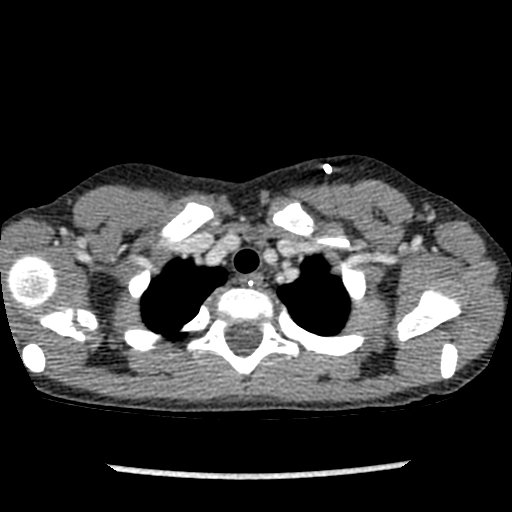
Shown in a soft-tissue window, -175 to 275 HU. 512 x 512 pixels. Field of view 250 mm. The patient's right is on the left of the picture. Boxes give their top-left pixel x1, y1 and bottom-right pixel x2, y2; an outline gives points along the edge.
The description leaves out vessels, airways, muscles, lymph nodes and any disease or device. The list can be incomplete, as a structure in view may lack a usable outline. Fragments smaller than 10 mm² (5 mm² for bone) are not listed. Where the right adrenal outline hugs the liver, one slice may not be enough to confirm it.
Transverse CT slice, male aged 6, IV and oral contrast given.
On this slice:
| Structure | Location |
|---|---|
| Right lung | outline [175, 260, 190, 262, 196, 268, 221, 268, 225, 273, 225, 280, 209, 292, 200, 303, 197, 312, 181, 325, 178, 330, 181, 335, 177, 338, 153, 331, 146, 324, 142, 314, 142, 297, 150, 283] |
| Spinal canal | x1=224 y1=320 x2=263 y2=356 |
| Esophagus | x1=239 y1=273 x2=263 y2=289 |
| Left lung | outline [314, 257, 322, 260, 326, 266, 325, 273, 340, 282, 347, 293, 345, 320, 339, 330, 330, 335, 321, 335, 299, 325, 278, 294, 281, 286, 292, 284, 302, 275, 302, 265, 306, 260] |
| Bones | x1=8 y1=256 x2=55 y2=306; x1=23 y1=343 x2=45 y2=371; outline [67, 309, 70, 309, 73, 312, 71, 317, 72, 326, 75, 328, 76, 331, 81, 332, 86, 337, 83, 341, 76, 340, 71, 336, 60, 335, 52, 329, 45, 327, 41, 323, 41, 318, 44, 316, 54, 312, 64, 313]; x1=76 y1=309 x2=97 y2=330; x1=125 y1=329 x2=156 y2=351; x1=128 y1=271 x2=150 y2=297; outline [189, 202, 207, 206, 213, 212, 213, 216, 206, 220, 182, 240, 178, 239, 170, 243, 169, 240, 171, 238, 168, 235, 164, 235, 163, 230, 168, 223, 185, 208]; x1=183 y1=306 x2=209 y2=330; outline [218, 319, 226, 324, 223, 328, 223, 336, 227, 346, 236, 356, 247, 357, 255, 351, 262, 341, 264, 325, 268, 323, 281, 338, 296, 344, 298, 352, 296, 355, 278, 352, 269, 353, 265, 355, 252, 370, 244, 373, 239, 372, 223, 356, 216, 352, 212, 352, 211, 350, 202, 350, 199, 352, 198, 349, 188, 349, 188, 345, 194, 340, 203, 337, 209, 331, 212, 324]; x1=218 y1=289 x2=271 y2=319; x1=273 y1=202 x2=312 y2=235; outline [284, 309, 288, 317, 297, 326, 307, 332, 321, 337, 355, 335, 362, 338, 361, 343, 355, 349, 339, 356, 317, 353, 313, 350, 308, 350, 299, 341, 288, 337, 280, 327, 278, 318]; x1=342 y1=269 x2=365 y2=300; outline [426, 291, 438, 293, 453, 300, 455, 303, 459, 304, 458, 308, 460, 312, 423, 333, 401, 341, 398, 337, 397, 325, 405, 315, 411, 312, 419, 304, 421, 296]; x1=440 y1=343 x2=457 y2=378 |
| Skin surface | outline [346, 154, 379, 160, 453, 202, 476, 219, 510, 255, 510, 301, 497, 339, 483, 368, 465, 385, 447, 394, 393, 408, 201, 413, 81, 405, 53, 397, 35, 383, 20, 355, 1, 303, 0, 236, 3, 221, 23, 210, 49, 202, 93, 174, 118, 164, 145, 163, 185, 174, 245, 180, 305, 160] |